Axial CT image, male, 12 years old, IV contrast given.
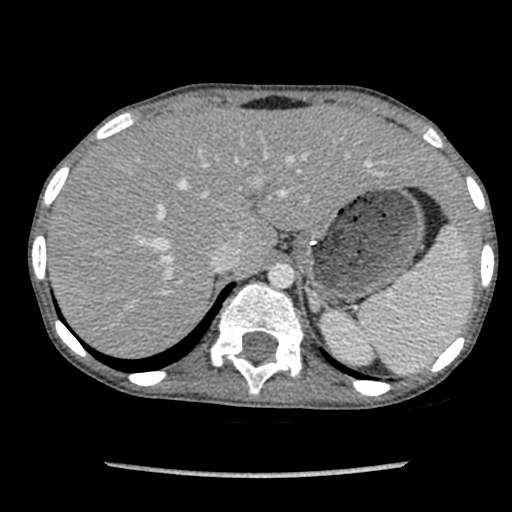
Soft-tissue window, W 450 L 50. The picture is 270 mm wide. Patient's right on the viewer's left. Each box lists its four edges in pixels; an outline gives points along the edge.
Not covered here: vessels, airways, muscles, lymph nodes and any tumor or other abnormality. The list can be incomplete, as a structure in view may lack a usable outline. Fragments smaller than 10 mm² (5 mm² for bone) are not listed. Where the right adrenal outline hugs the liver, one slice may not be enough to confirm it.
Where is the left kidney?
At left=320, top=309, right=373, bottom=366.
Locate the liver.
Outline (315, 104) (337, 104) (380, 116) (435, 148) (454, 166) (479, 221) (480, 251) (475, 273) (460, 230) (428, 195) (408, 185) (380, 182) (353, 192) (305, 229) (281, 230) (255, 271) (220, 273) (215, 279) (209, 303) (192, 327) (161, 351) (143, 357) (119, 357) (90, 345) (74, 330) (57, 301) (50, 281) (50, 220) (70, 174) (92, 148) (143, 122) (212, 107) (284, 110).
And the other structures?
- Right lung: outline (228, 286) (230, 286) (228, 293) (223, 298) (217, 312) (197, 342) (184, 355) (162, 367) (147, 371) (123, 371) (97, 359) (91, 352) (95, 351) (104, 356) (116, 358) (118, 360) (143, 360) (145, 358) (151, 358) (157, 354) (161, 354) (182, 341) (204, 319) (216, 303) (220, 293)
- Vertebral canal: left=245, top=333, right=274, bottom=360
- Stomach: outline (380, 185) (405, 190) (421, 208) (423, 235) (414, 258) (392, 281) (367, 295) (351, 300) (336, 300) (322, 295) (307, 282) (296, 263) (293, 246) (297, 237) (319, 224) (351, 196)
- Left adrenal: left=303, top=285, right=328, bottom=312
- Left lung: outline (331, 359) (339, 363) (343, 367) (354, 372) (354, 374) (338, 368) (332, 363)
- Spleen: outline (444, 224) (457, 228) (467, 252) (473, 279) (467, 317) (451, 341) (425, 367) (410, 374) (392, 373) (383, 364) (358, 321) (356, 308) (413, 267) (429, 250)
- Bone: left=32, top=236, right=46, bottom=278; outline (64, 167) (68, 169) (68, 172) (63, 185) (53, 200) (49, 204) (47, 204) (44, 201) (46, 189) (55, 174); outline (57, 321) (59, 321) (76, 339) (85, 352) (85, 355) (82, 356) (76, 353) (63, 341) (55, 327); outline (127, 113) (129, 114) (132, 120) (131, 124) (106, 137) (97, 137) (98, 131) (103, 126) (114, 118); left=129, top=371, right=165, bottom=385; outline (254, 284) (289, 300) (302, 334) (299, 342) (301, 366) (298, 372) (293, 376) (289, 367) (275, 371) (264, 380) (257, 393) (250, 392) (248, 381) (227, 354) (221, 356) (220, 365) (213, 363) (211, 354) (211, 349) (220, 336) (222, 315) (245, 287) with a hole (255, 329) (264, 330) (277, 338) (279, 345) (275, 363) (255, 368) (234, 356) (242, 348) (242, 334); left=353, top=380, right=389, bottom=395; left=424, top=128, right=441, bottom=147; outline (458, 338) (463, 339) (463, 345) (457, 355) (442, 368) (433, 371) (432, 366) (439, 356); left=467, top=177, right=484, bottom=209; left=480, top=245, right=493, bottom=285
- Body surface (skin): outline (197, 83) (341, 84) (369, 88) (422, 114) (451, 142) (476, 173) (487, 193) (497, 239) (497, 276) (473, 347) (441, 382) (412, 399) (376, 409) (235, 407) (131, 395) (85, 373) (57, 349) (46, 329) (28, 268) (30, 229) (44, 182) (61, 159) (110, 114) (162, 92)